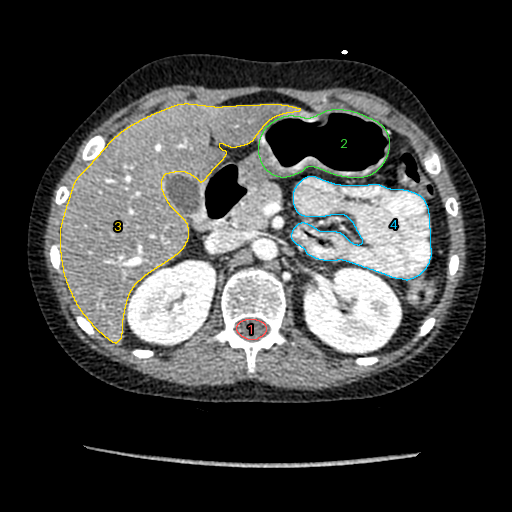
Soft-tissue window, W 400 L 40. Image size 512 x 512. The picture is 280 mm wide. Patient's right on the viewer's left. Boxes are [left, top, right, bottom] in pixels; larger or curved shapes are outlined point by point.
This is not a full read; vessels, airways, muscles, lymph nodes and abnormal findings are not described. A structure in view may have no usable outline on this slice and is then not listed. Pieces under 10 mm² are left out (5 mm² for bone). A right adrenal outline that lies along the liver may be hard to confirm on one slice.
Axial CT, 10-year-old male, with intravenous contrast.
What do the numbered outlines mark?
1: spinal canal
2: stomach
3: liver
4: small intestine
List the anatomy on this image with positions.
Liver: outline 184,103 215,107 281,104 300,110 273,117 247,144 230,147 220,143 226,154 201,182 184,171 163,176 163,193 187,223 188,238 177,254 134,285 124,309 121,338 115,343 99,332 82,313 66,282 60,252 60,227 66,205 77,177 115,136 151,114. Right kidney at outline 185,260 206,262 215,271 215,287 207,315 198,329 180,343 160,345 140,339 132,331 127,319 128,305 134,292 157,271. The gallbladder is at [163, 173, 202, 217]. Duodenum: outline 245,156 253,156 262,166 264,170 262,180 215,229 201,231 195,226 193,220 202,209 206,181 222,165. The pancreas is at outline 266,181 272,181 278,184 282,192 281,202 276,199 268,201 259,210 267,220 266,226 260,229 246,229 233,225 231,220 235,211. Spinal canal at [236, 319, 266, 339]. The stomach is at outline 331,109 357,112 384,127 389,137 389,149 375,172 363,177 347,177 308,166 293,175 280,177 264,168 258,144 266,126 283,116 309,118. Small intestine at outline 307,176 341,185 379,184 420,195 429,213 431,256 426,268 406,280 345,260 323,260 307,254 291,238 293,228 301,222 320,231 340,232 354,244 362,242 353,223 343,214 304,216 296,211 293,191. The left kidney is at outline 345,267 361,268 375,274 388,284 399,301 401,318 397,328 385,344 373,351 347,353 337,350 319,339 304,317 303,297 307,285 316,277 329,278. Large intestine: outline 404,151 408,151 414,156 424,175 432,183 434,189 434,194 432,197 425,197 416,191 405,187 400,183 397,174 397,163 400,154; [408, 277, 436, 308]. Bones at [50, 246, 60, 268]; [55, 187, 69, 204]; [77, 316, 93, 333]; [82, 136, 104, 160]; [133, 350, 152, 358]; outline 248,270 261,270 272,275 281,284 285,299 281,324 277,329 277,334 283,341 274,342 268,348 260,348 256,352 253,371 249,371 246,352 242,347 234,348 227,340 220,341 216,337 226,329 222,312 224,288 234,275 with a hole 245,317 260,317 271,327 271,332 257,342 243,340 232,328 236,321; [356, 357, 377, 365]; [421, 318, 434, 335]; [424, 154, 440, 173]; [445, 198, 457, 215]; [449, 255, 458, 274]. Skin surface: outline 181,54 213,54 259,61 353,60 387,72 417,97 467,170 479,196 485,226 483,274 471,316 450,350 423,376 401,389 367,399 314,403 205,403 118,389 85,371 60,346 40,310 28,269 28,226 40,180 69,136 126,77 154,60.